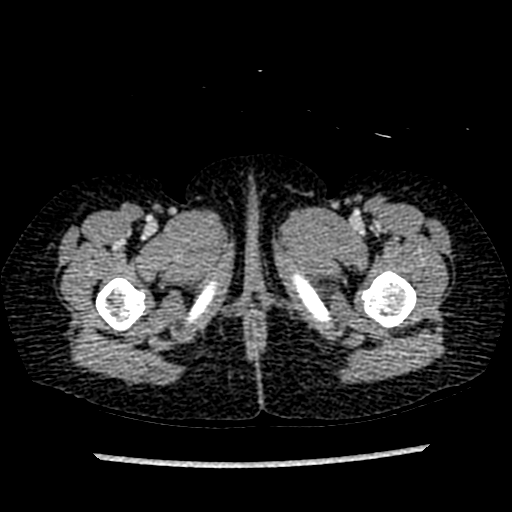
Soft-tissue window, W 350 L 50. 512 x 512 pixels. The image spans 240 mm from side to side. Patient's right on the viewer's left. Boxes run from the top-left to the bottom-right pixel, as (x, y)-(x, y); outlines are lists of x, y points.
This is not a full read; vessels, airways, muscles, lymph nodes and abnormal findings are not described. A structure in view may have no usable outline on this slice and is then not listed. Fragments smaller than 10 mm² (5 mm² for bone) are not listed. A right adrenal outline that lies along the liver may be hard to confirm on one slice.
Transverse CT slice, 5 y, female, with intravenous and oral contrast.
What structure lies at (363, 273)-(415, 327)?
Upper left femur.
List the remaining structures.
- Rectum: (243, 309)-(264, 344)
- Upper right femur: (95, 277)-(144, 329)
- Remaining bones: (190, 283)-(213, 317); outline (296, 276) (299, 276) (305, 280) (314, 290) (319, 300) (328, 312) (326, 319) (321, 320) (315, 317) (314, 314) (309, 310) (309, 308) (304, 303) (303, 299) (297, 290) (298, 289) (295, 283)
- Body surface (skin): outline (252, 153) (288, 156) (334, 185) (364, 171) (398, 169) (433, 178) (455, 192) (477, 217) (510, 274) (510, 301) (493, 349) (480, 372) (465, 383) (407, 407) (348, 420) (294, 420) (269, 416) (237, 421) (154, 419) (100, 407) (36, 380) (22, 358) (1, 301) (0, 271) (1, 262) (36, 213) (65, 188) (89, 178) (140, 174) (169, 190) (178, 191) (207, 165) (230, 156)